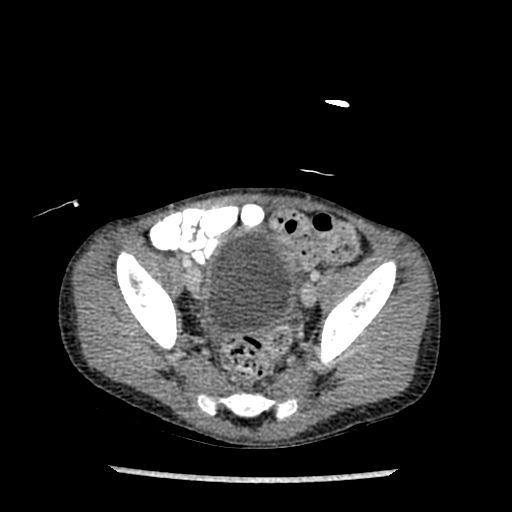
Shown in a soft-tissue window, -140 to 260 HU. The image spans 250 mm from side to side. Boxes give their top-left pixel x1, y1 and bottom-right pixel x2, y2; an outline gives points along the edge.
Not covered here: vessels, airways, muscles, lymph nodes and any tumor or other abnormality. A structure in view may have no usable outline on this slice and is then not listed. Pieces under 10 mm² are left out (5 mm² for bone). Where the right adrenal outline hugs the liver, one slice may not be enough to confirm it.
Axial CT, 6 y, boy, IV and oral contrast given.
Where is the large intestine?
Outline [279, 209, 297, 210, 310, 215, 327, 213, 349, 224, 355, 229, 359, 238, 357, 254, 351, 260, 337, 265, 301, 267, 292, 261, 276, 242, 270, 228, 269, 218, 273, 211]; 9.6 cm².
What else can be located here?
- Small intestine: outline [244, 204, 262, 206, 265, 211, 263, 221, 223, 232, 202, 265, 197, 264, 182, 250, 156, 247, 151, 242, 149, 232, 151, 228, 177, 212]; 8.9 cm²
- Urinary bladder: outline [256, 231, 261, 231, 275, 245, 293, 269, 297, 285, 292, 307, 277, 321, 260, 327, 223, 333, 210, 331, 202, 323, 201, 308, 212, 257, 235, 236]; 17.9 cm²
- Rectum: outline [282, 328, 290, 329, 294, 334, 293, 338, 274, 372, 263, 381, 253, 384, 233, 384, 213, 376, 208, 370, 207, 352, 215, 342, 236, 335, 270, 335]; 8.2 cm²
- Bones: outline [123, 252, 132, 255, 171, 300, 176, 315, 176, 337, 169, 347, 160, 345, 144, 329, 124, 299, 117, 278, 117, 260]; x1=198 y1=395 x2=214 y2=415; x1=221 y1=394 x2=273 y2=415; x1=277 y1=400 x2=296 y2=418; outline [390, 261, 395, 267, 395, 276, 391, 291, 384, 304, 344, 350, 325, 362, 321, 357, 321, 335, 325, 320, 331, 311, 375, 269]
- Skin surface: outline [250, 186, 308, 192, 394, 228, 410, 236, 422, 248, 437, 283, 441, 331, 431, 380, 423, 394, 408, 407, 386, 419, 320, 441, 277, 449, 249, 449, 199, 435, 145, 413, 103, 391, 74, 366, 60, 333, 58, 298, 64, 273, 78, 247, 95, 230, 114, 220, 205, 192]